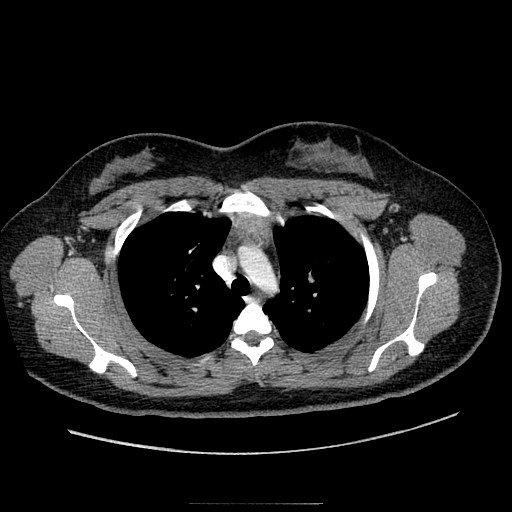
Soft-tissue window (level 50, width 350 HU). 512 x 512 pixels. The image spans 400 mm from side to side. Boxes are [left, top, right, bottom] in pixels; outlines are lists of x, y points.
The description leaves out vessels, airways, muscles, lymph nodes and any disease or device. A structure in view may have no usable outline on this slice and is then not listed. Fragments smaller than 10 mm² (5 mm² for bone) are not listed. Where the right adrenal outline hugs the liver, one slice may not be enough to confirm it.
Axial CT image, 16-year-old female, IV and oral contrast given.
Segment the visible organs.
The right breast is at outline 143,133 171,134 200,142 213,148 217,159 214,166 205,172 128,183 81,209 68,209 61,204 60,184 75,162 106,142. Right lung at outline 167,212 186,212 199,214 208,220 227,220 229,230 211,259 211,268 229,290 240,277 249,285 249,290 240,296 243,306 231,322 225,339 198,355 169,351 146,338 134,324 120,288 118,262 126,239 135,230 with a hole 198,242 200,244 188,255 187,250 with a hole 193,305 198,307 195,314 187,311. Spinal canal: [244, 331, 261, 344]. The left breast is at outline 306,121 353,126 384,141 397,159 395,176 389,183 375,186 328,176 271,173 250,162 247,147 254,135 274,126. The esophagus is at [248, 292, 262, 303]. The left lung is at outline 303,216 336,222 363,252 369,278 367,298 356,320 340,337 310,351 302,351 287,343 263,309 280,293 282,275 274,232 288,221 with a hole 310,270 316,280 312,284 307,282. The skeleton is at outline 58,294 68,295 71,297 74,303 74,316 82,329 104,351 121,357 130,362 136,371 136,374 134,376 121,364 112,359 107,362 106,368 102,372 95,371 90,367 90,364 95,356 93,344 89,338 77,327 70,310 65,306 59,306 55,303 53,299 54,296; outline 139,209 141,212 136,224 123,240 119,249 111,255 109,253 111,253 116,246 116,233 118,228 130,216 136,214 139,211; [169, 200, 190, 210]; [221, 192, 268, 215]; outline 267,337 271,338 273,345 260,355 257,363 254,365 244,353 232,347 231,344 235,339 240,339 245,342 249,347 258,347 260,342; [234, 303, 270, 334]; [306, 206, 333, 217]; outline 362,237 369,242 374,251 379,276 377,298 375,301 375,305 367,319 366,316 368,312 370,291 370,269; outline 430,272 433,272 436,275 436,280 422,292 417,306 417,312 415,315 415,321 413,325 413,336 418,342 423,344 422,349 418,353 411,355 408,350 408,344 402,339 396,340 389,344 381,352 376,366 370,371 368,368 376,350 402,334 409,327 414,317 413,310 415,308 416,298 419,291 419,277. The outer skin contour is at outline 303,121 348,124 370,132 454,184 483,214 499,254 501,281 489,329 461,365 418,391 366,405 268,417 203,419 114,413 63,395 29,372 14,338 1,291 1,229 16,213 44,193 79,158 115,138 154,132 214,146 230,146 274,126.